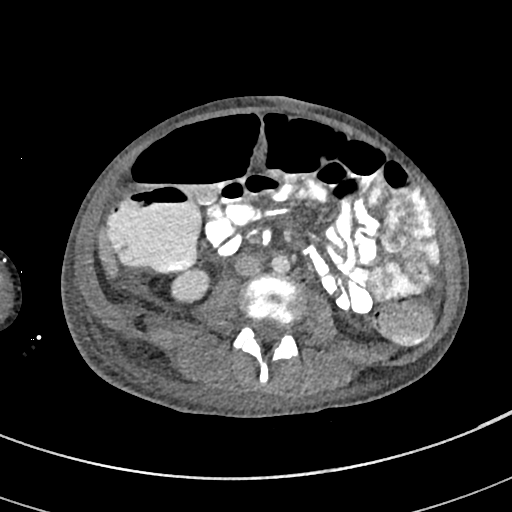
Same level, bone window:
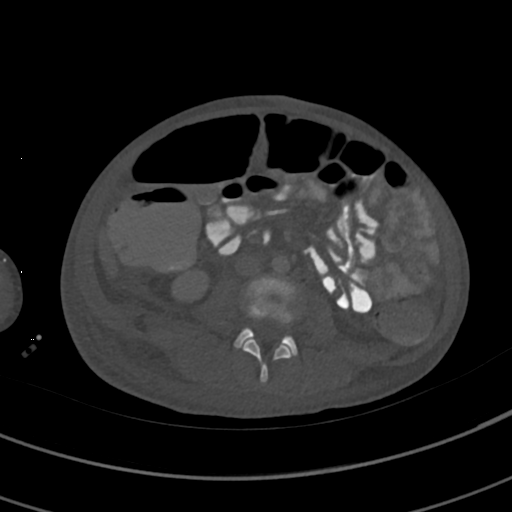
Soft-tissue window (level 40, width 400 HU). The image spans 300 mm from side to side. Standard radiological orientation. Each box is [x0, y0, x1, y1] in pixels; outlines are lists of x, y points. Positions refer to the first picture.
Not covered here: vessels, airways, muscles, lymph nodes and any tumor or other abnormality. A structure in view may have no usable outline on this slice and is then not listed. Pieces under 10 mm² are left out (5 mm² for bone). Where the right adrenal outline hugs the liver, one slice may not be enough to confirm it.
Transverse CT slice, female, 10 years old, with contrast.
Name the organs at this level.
Liver, small bowel, large bowel and right kidney.
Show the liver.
Outline 102,226 105,228 118,267 117,274 112,278 107,277 104,271 101,258 99,234.
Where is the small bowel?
Outline 352,137 375,144 402,163 427,200 441,250 439,272 427,295 408,291 380,301 369,312 347,312 333,302 314,268 300,251 309,233 321,232 336,217 339,212 336,201 320,203 310,199 299,203 276,220 274,238 268,246 262,245 259,235 253,235 233,255 225,257 217,253 204,232 202,207 215,203 226,184 257,172 314,174 336,161.
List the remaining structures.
- Large bowel: outline 267,111 304,116 333,126 346,135 347,141 334,160 316,171 284,173 261,166 261,133 247,173 240,179 225,183 214,201 199,206 197,259 192,265 168,273 141,271 123,265 110,238 108,215 132,190 129,171 135,157 152,141 184,124 242,112 253,112 261,118; outline 412,292 421,294 428,301 432,308 434,319 431,331 426,339 416,345 404,346 394,343 377,330 372,321 372,311 383,302
- Right kidney: [170, 269, 209, 303]
- Bone: outline 245,328 248,328 253,333 253,337 259,347 260,360 254,355 235,345 237,337; [249, 278, 293, 321]; [260, 364, 267, 381]; [274, 336, 297, 359]
- Body surface (skin): [1, 253, 21, 328]; outline 266,95 302,100 359,119 395,146 433,184 459,229 469,273 465,310 450,345 430,370 391,395 368,403 305,414 239,418 184,413 115,387 99,376 80,354 62,306 60,283 64,253 86,194 118,154 160,124 217,100